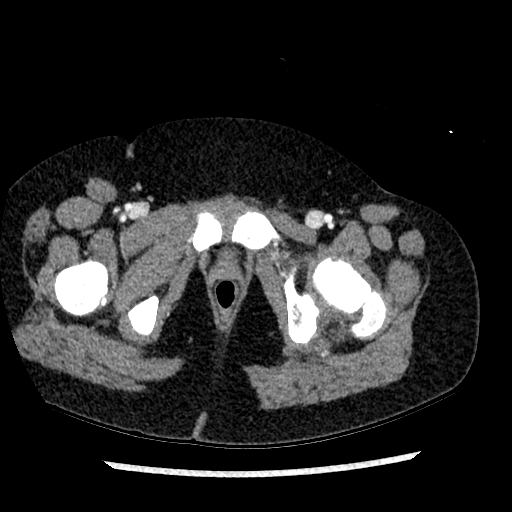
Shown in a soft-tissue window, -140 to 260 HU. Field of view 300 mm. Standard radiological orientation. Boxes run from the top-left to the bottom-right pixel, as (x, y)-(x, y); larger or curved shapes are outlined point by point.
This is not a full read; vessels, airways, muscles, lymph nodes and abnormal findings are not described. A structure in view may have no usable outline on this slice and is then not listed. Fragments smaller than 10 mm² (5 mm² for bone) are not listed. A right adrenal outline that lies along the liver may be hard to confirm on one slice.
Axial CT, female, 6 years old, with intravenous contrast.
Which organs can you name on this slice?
Bladder, rectum, upper right femur and upper left femur.
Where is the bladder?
Outline (223, 245) (234, 245) (237, 247) (239, 252) (239, 261) (237, 263) (220, 263) (216, 259) (218, 250).
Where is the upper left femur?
Outline (329, 257) (344, 260) (381, 298) (385, 306) (385, 316) (380, 327) (370, 335) (359, 336) (352, 331) (352, 326) (363, 315) (360, 308) (354, 312) (340, 309) (326, 300) (318, 291) (314, 271) (322, 260).
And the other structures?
- Rectum: outline (223, 280) (232, 280) (237, 286) (237, 296) (235, 303) (233, 308) (227, 315) (219, 308) (214, 295) (214, 285) (217, 282)
- Upper right femur: outline (88, 261) (98, 262) (107, 270) (108, 297) (106, 303) (103, 305) (85, 314) (77, 315) (66, 310) (59, 302) (55, 289) (56, 278) (64, 268)
- Remaining bones: outline (152, 296) (155, 296) (158, 299) (158, 308) (156, 312) (156, 320) (154, 326) (148, 334) (139, 333) (132, 327) (128, 317) (128, 312) (136, 305); outline (204, 212) (212, 214) (220, 223) (222, 235) (219, 241) (199, 251) (194, 247) (190, 239) (193, 236) (198, 225) (198, 215); outline (248, 211) (262, 214) (271, 224) (278, 237) (272, 238) (263, 247) (257, 249) (252, 249) (238, 241) (233, 241) (231, 237) (234, 225) (237, 219); outline (290, 275) (292, 275) (293, 286) (296, 293) (300, 296) (308, 294) (318, 309) (318, 314) (316, 316) (316, 330) (306, 343) (295, 342) (290, 337) (287, 329) (288, 318) (284, 284)
- Body surface (skin): outline (215, 116) (266, 120) (304, 132) (339, 152) (382, 187) (428, 206) (451, 224) (471, 257) (479, 291) (477, 346) (471, 365) (457, 386) (431, 401) (365, 427) (277, 445) (226, 446) (153, 437) (80, 417) (53, 405) (44, 397) (20, 354) (1, 298) (1, 214) (12, 187) (41, 161) (86, 140) (101, 136) (132, 137) (163, 122)